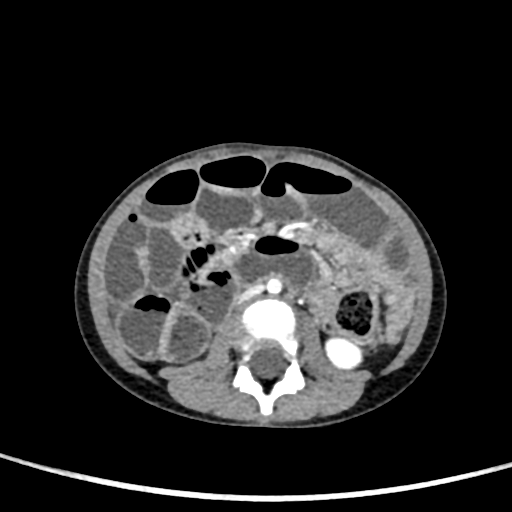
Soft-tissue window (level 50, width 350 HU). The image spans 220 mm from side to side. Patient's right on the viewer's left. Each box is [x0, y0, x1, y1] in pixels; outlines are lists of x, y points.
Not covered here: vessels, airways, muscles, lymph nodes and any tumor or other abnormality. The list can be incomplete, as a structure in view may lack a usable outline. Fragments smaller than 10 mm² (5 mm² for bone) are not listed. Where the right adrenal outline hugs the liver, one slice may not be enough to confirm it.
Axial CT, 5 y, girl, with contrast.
Structures:
| Organ or tissue | Where |
|---|---|
| Small intestine | outline 239,153 305,162 341,174 368,191 401,228 411,245 415,262 414,290 386,307 370,286 342,288 325,284 300,295 278,277 268,277 238,295 208,346 197,357 179,363 148,362 133,357 116,333 104,292 103,258 114,230 141,194 162,174 |
| Large intestine | outline 325,286 344,291 355,287 370,288 378,297 379,318 384,326 385,313 413,295 413,313 403,341 397,346 379,346 376,354 365,356 361,347 348,337 323,333 308,311 306,303 314,290 |
| Left kidney | [325, 337, 362, 369] |
| Skeleton | outline 294,359 303,378 304,385 295,393 286,393 278,396 273,401 271,412 269,414 266,415 261,412 259,402 253,395 240,391 239,387 233,384 239,367 242,365 245,366 249,370 252,378 261,387 262,393 268,396 272,392 274,386 283,379 286,370; [243, 300, 297, 355] |
| Outer skin contour | outline 223,146 288,147 330,156 390,188 427,231 445,279 445,318 437,345 425,367 388,402 348,422 320,429 285,430 205,423 163,410 136,397 114,381 88,350 76,318 74,288 80,255 93,227 111,203 140,178 187,154 |